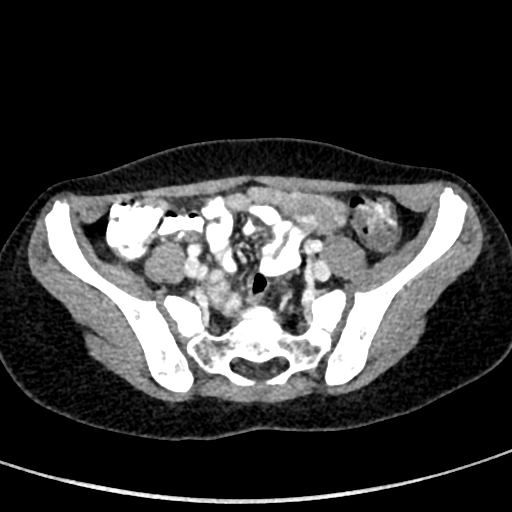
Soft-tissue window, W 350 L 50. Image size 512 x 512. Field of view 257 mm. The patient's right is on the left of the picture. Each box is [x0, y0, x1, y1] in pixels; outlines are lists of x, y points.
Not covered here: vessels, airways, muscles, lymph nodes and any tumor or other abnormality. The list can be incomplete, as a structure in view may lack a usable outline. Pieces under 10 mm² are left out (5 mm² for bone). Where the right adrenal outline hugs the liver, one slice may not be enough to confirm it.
Pediatric CT, axial slice, female aged 9, contrast given.
On this slice:
Large bowel: outline 152,195 165,196 169,204 157,224 145,252 136,259 123,259 111,249 106,238 110,209 118,200; outline 255,271 258,271 267,278 269,284 261,300 253,304 249,303 246,300 246,290 248,280; outline 357,193 378,194 386,197 394,204 399,235 397,244 392,251 384,254 371,252 350,228 348,224 348,202. The small bowel is at outline 250,185 344,200 347,203 346,222 340,229 324,236 318,237 313,232 307,234 299,246 301,264 291,271 269,277 259,268 261,247 268,236 263,231 244,234 242,228 247,217 239,212 231,234 237,271 229,280 242,298 242,304 233,317 227,317 211,306 206,295 204,281 214,264 208,247 199,241 173,241 162,235 155,238 154,233 169,206 198,209 204,195 245,193. The bone is at outline 57,201 68,206 73,235 88,264 105,280 127,294 155,302 193,378 186,391 169,389 154,378 143,348 117,304 101,290 72,273 54,255 49,245 45,217; outline 334,290 344,293 345,305 335,327 328,333 331,340 329,349 313,367 293,372 282,384 268,383 290,367 289,360 282,355 263,361 233,357 228,363 230,370 253,382 251,385 239,385 221,373 203,370 187,351 187,344 194,337 179,331 177,322 164,305 167,296 177,296 194,304 199,308 203,330 217,338 242,321 248,310 264,307 272,312 273,320 283,334 298,337 310,328 309,323 313,319 311,307 321,296; outline 446,188 450,188 466,205 457,237 437,259 395,293 370,342 363,367 347,381 330,385 325,378 328,360 340,340 354,306 356,292 368,292 383,285 417,256 434,229 440,196. The body surface (skin) is at outline 253,137 290,137 326,142 384,160 445,170 469,183 510,233 510,356 472,383 418,411 375,425 338,432 261,430 214,440 144,441 89,429 25,396 1,370 0,249 1,242 33,201 46,189 64,180 109,170 168,148 207,140.